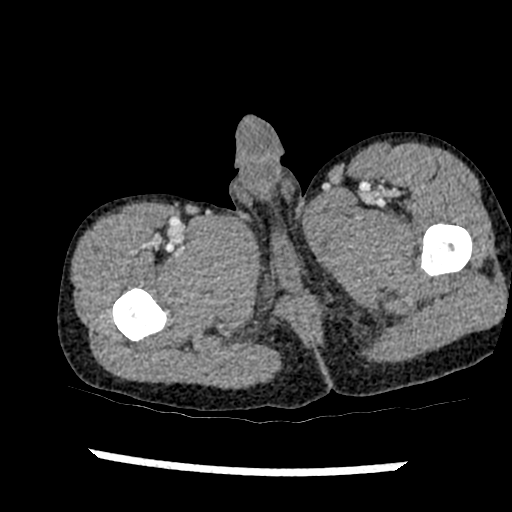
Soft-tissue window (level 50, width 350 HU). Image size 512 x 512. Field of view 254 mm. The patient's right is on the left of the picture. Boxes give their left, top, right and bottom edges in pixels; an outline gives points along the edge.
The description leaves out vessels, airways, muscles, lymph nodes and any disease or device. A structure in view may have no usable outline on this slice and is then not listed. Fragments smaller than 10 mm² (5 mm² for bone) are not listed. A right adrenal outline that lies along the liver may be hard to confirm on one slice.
Pediatric CT, axial slice, male, 9 years old, IV contrast given.
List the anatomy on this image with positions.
Gonads (testes): left=232, top=182, right=253, bottom=209; left=280, top=176, right=294, bottom=204. Skeleton at left=112, top=288, right=166, bottom=340; left=421, top=223, right=472, bottom=275. Outer skin contour: outline (250, 117) (263, 120) (273, 129) (287, 166) (302, 179) (311, 177) (350, 146) (389, 132) (416, 132) (443, 140) (478, 168) (510, 220) (511, 239) (510, 301) (493, 347) (485, 357) (443, 377) (385, 393) (329, 395) (296, 408) (245, 411) (195, 411) (139, 401) (97, 389) (74, 372) (60, 344) (57, 311) (64, 261) (81, 223) (100, 206) (134, 195) (169, 194) (209, 203) (223, 201) (228, 195) (234, 172) (236, 132) (241, 122).